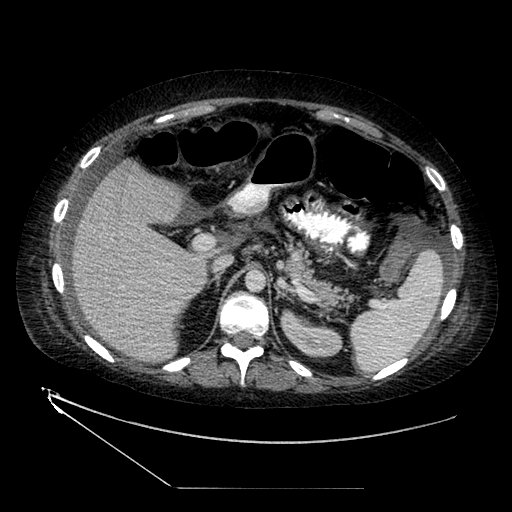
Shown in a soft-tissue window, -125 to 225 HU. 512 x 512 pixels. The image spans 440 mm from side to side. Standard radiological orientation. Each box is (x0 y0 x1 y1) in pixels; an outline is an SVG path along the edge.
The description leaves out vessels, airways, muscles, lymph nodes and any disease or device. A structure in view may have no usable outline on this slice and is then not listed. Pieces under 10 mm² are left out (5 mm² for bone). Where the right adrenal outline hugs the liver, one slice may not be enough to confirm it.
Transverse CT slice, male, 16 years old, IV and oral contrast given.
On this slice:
| Label | Position |
|---|---|
| Liver | outline M128 157L147 172L178 184L183 192L181 208L176 216L166 222H148L146 225L150 230L195 255L215 247L226 248L207 260L204 285L187 300L175 322V352L154 364L126 357L96 333L79 305L72 279V249L84 207L105 176Z |
| Large intestine | outline M237 117L246 118L261 128L256 147L238 163L203 169L183 164L151 167L138 158L136 144L139 138L146 134L159 130L177 132L183 128L192 131L203 124L217 128L226 120Z; outline M333 126L349 128L401 152L415 162L424 175L427 207L420 209L412 203H361L347 199L334 190L322 172L319 158L320 139Z; outline M405 225L408 226L416 234L413 239L411 252L399 276L391 282L382 281L378 275V265L380 260L391 242L398 235L400 228Z |
| Right adrenal gland | outline M218 270H220V287L218 297L215 298V282L214 281L211 286L207 290L206 289L209 280Z |
| Stomach | outline M289 131L304 132L313 139L315 163L311 177L302 183L275 190L267 206L258 213L246 216L226 213L222 209L224 199L248 179L270 140Z |
| Spinal canal | (234 330 253 347) |
| Left adrenal gland | outline M275 285L296 303V306H294L281 297L278 300L276 318L273 312Z |
| Small intestine | outline M308 190H315L332 202L342 200L364 209L367 219L373 226V234L369 248L363 255H354L327 245L312 243L283 224L277 213L280 203L291 194L301 196Z |
| Left kidney | outline M286 309L291 310L305 325L324 326L336 331L343 339V347L341 350L331 356L313 357L306 354L287 337L282 329L280 324V315Z |
| Pancreas | outline M290 239L298 241L307 250L311 258L312 267L320 278L348 288L357 295L359 299L358 303L350 307L339 305L312 291L296 275L290 272L285 257L286 247Z |
| Spleen | outline M428 248L436 251L442 266L441 292L431 320L404 356L373 373L362 371L350 339L352 322L364 312L390 304L418 255Z |
| Bones | (52 264 64 292); (54 199 68 222); outline M97 147H99V153L90 164L83 168L80 165L82 159L91 149Z; outline M87 335L103 346L113 358V361L107 360L94 351L88 345L84 338Z; (156 114 174 122); outline M184 357L189 358L190 361L181 369L171 372L164 369L165 365Z; (220 294 268 337); outline M225 343H229L243 352L257 346L263 349V353L261 355L252 358L248 362L245 375L243 377V383L241 382V371L237 361L232 357L225 356L221 352V348Z; outline M290 360H293L302 365L310 372L311 375H300L290 365Z; outline M402 358H406L407 361L397 371L379 379L373 378L382 368Z; outline M427 167L435 170L440 175L445 184L444 189H438L433 183L426 172Z; outline M451 289L455 290V301L451 311L442 319L440 317L441 307L446 294Z; (450 225 462 248) |
| Skin surface | outline M233 68L298 72L363 88L411 114L447 151L481 210L497 269L495 324L483 349L467 366L429 389L380 403L237 409L190 405L143 395L87 371L64 365L43 353L32 342L22 322L16 297L18 248L32 198L60 151L98 113L137 90L187 74Z |